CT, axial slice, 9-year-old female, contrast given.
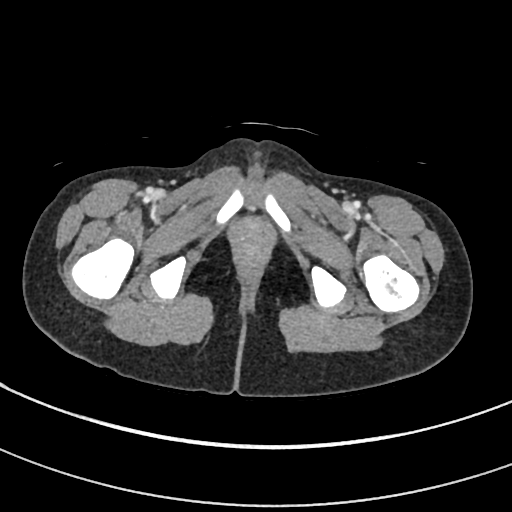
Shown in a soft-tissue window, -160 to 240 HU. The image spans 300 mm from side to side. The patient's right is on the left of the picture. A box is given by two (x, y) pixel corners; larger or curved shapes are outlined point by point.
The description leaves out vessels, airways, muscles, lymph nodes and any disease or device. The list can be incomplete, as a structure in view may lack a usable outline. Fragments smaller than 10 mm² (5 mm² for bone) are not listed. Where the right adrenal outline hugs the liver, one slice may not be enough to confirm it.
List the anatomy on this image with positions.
- Right proximal femur: outline (115, 238) (119, 238) (129, 244) (133, 249) (133, 255) (129, 268) (116, 292) (111, 297) (99, 298) (91, 295) (77, 284) (73, 276) (73, 269) (83, 256) (97, 250)
- Left proximal femur: outline (380, 255) (384, 255) (401, 270) (411, 275) (417, 284) (419, 292) (416, 299) (404, 309) (384, 311) (374, 303) (368, 293) (364, 276) (364, 263)
- Other bones: outline (180, 257) (183, 257) (185, 259) (185, 265) (178, 290) (172, 298) (162, 298) (157, 294) (151, 284) (150, 275); outline (236, 190) (240, 193) (243, 199) (241, 206) (224, 222) (219, 222) (217, 220) (218, 212); outline (269, 195) (273, 197) (289, 220) (290, 225) (288, 230) (284, 230) (266, 209) (265, 202) (266, 198); outline (315, 266) (326, 271) (345, 288) (343, 297) (332, 306) (323, 306) (317, 300) (311, 275) (312, 268)
- Outer skin contour: outline (236, 138) (279, 142) (322, 171) (372, 180) (411, 192) (433, 203) (449, 218) (467, 253) (473, 295) (465, 331) (442, 361) (413, 377) (348, 393) (310, 397) (216, 395) (169, 389) (123, 377) (69, 354) (37, 327) (23, 298) (24, 257) (39, 217) (63, 187) (80, 176) (109, 168) (187, 164)